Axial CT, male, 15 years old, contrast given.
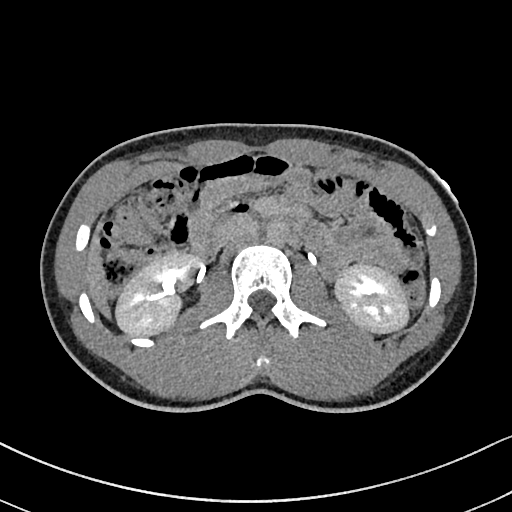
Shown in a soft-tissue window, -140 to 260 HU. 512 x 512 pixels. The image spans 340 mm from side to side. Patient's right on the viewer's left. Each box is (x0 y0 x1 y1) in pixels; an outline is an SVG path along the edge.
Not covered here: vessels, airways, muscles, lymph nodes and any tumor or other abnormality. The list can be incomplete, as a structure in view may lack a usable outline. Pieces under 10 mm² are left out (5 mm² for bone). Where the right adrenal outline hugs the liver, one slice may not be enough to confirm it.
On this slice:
Vertebral canal: (249 291 274 310)
Liver: outline M104 214L105 217L97 235V255L101 282L107 308L111 318L110 320L97 307L90 292L87 281V266L92 237L96 225Z
Duodenum: outline M265 196H275L279 200L281 205L279 212L273 216H263L252 212L235 214L226 220L218 229L217 247L214 258L210 261L203 259L200 253L204 234L214 214L232 202Z
Small bowel: outline M243 153L256 156L271 154L303 168L330 169L346 178L374 184L405 209L407 220L423 250V266L411 265L397 276L379 265L356 261L345 264L331 283H327L319 272L314 251L301 241L293 225L279 216L285 193L280 186L237 193L221 202L207 221L197 254L187 250L164 253L155 243L120 246L102 231L110 215L153 180L175 176L191 186L204 165Z
Large bowel: outline M101 236L105 237L121 249L140 250L148 246H156L160 251V255L157 258L143 265L128 279L111 301L107 299L102 278L99 257V239Z; (178 165 198 184); (401 268 425 309)
Right kidney: outline M174 253H188L201 259L195 279L181 293L180 308L174 323L167 330L154 335H133L123 331L115 318V307L121 291L142 268Z
Left kidney: outline M357 264L375 266L397 280L408 310V320L402 328L389 333H375L356 325L349 318L335 296L334 287L340 272L348 266Z
Bone: (76 225 89 250); outline M83 293L88 298L94 316V320L92 322L89 321L84 315L79 304L80 296Z; (131 338 153 347); outline M256 245L275 248L287 258L292 275L290 299L299 309L323 320L324 326L303 321L298 326L297 336L294 337L272 311L277 299L264 287L254 290L248 296L247 303L252 309L251 313L229 339L226 337V324L222 321L204 328L200 327L203 322L221 313L231 304L234 293L231 278L234 260L243 249Z; (426 226 435 235); (429 278 440 306)
Body surface (skin): outline M223 122L312 124L368 134L411 152L448 185L473 239L477 262L475 297L467 325L455 346L439 366L411 391L386 405L348 413L315 411L261 394L201 411H160L118 397L86 373L65 350L54 332L44 304L40 256L50 221L71 184L94 159L126 140L160 130Z